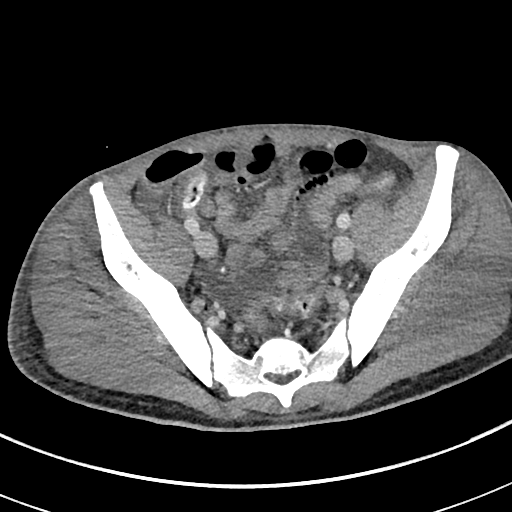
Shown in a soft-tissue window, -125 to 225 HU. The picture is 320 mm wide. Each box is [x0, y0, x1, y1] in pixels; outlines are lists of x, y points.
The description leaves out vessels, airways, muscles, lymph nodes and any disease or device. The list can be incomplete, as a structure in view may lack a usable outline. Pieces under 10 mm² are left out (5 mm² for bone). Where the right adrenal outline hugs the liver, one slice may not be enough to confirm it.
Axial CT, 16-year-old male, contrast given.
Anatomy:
The large intestine is at [143, 148, 204, 185]; outline 327,277 329,277 329,280 321,301 310,318 298,319 269,314 267,316 269,330 266,333 252,336 247,332 241,315 242,299 247,290 258,289 280,296 291,292 306,292; [354, 169, 397, 200]. The small intestine is at outline 352,137 360,138 369,148 368,175 354,190 336,201 329,237 330,266 324,276 306,290 277,294 260,287 235,289 227,280 225,255 228,241 214,229 214,219 180,218 167,212 170,187 175,179 203,165 212,154 264,141 294,148 333,150 336,144. The skeleton is at outline 439,145 447,145 458,153 451,188 451,219 446,236 412,274 383,329 362,359 356,365 352,364 348,339 348,353 334,377 301,386 293,393 287,407 269,392 231,395 214,378 211,358 212,384 206,385 184,363 145,306 126,291 106,267 90,192 91,186 98,182 101,182 132,249 176,289 185,308 199,322 212,357 214,353 208,328 236,356 246,360 251,360 271,339 290,340 312,355 343,319 345,338 348,339 352,308 372,270 398,250 415,231 433,187 437,169 435,152 with a hole 297,368 302,372 300,375 285,385 269,382 263,377 267,371 285,373. Outer skin contour: outline 271,123 326,124 402,140 439,140 461,146 475,155 493,173 511,199 510,361 423,399 366,417 260,432 197,431 107,413 64,399 27,377 12,359 8,347 9,310 26,252 55,204 89,175 134,156 164,148 190,134 228,126.